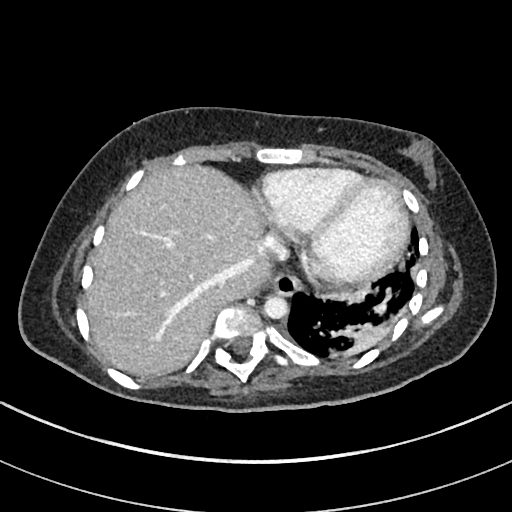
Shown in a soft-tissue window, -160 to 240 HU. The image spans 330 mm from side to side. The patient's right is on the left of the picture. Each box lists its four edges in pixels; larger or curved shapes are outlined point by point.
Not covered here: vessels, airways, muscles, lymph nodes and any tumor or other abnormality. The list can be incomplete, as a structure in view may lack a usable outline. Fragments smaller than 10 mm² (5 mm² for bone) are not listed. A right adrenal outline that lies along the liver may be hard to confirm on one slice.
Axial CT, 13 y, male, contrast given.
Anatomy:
- Liver: outline (190, 165) (217, 170) (247, 192) (262, 224) (261, 247) (271, 258) (273, 269) (268, 279) (257, 288) (227, 302) (217, 311) (199, 347) (181, 367) (160, 375) (130, 373) (104, 356) (92, 332) (88, 297) (94, 277) (94, 259) (114, 209) (130, 191) (158, 172)
- Vertebral canal: left=232, top=337, right=251, bottom=354
- Heart: outline (300, 165) (356, 169) (382, 178) (398, 190) (407, 208) (409, 231) (404, 250) (393, 267) (365, 285) (324, 290) (313, 285) (282, 257) (264, 224) (252, 185) (266, 171)
- Esophagus: left=274, top=273, right=296, bottom=295
- Left lung: outline (299, 292) (311, 294) (324, 301) (336, 301) (348, 305) (359, 304) (369, 299) (374, 300) (372, 309) (379, 320) (377, 323) (348, 324) (332, 330) (330, 332) (332, 337) (346, 338) (349, 345) (341, 350) (333, 349) (325, 356) (316, 355) (298, 344) (288, 331) (291, 300); left=377, top=272, right=413, bottom=312; left=412, top=234, right=416, bottom=243
- Bone: left=77, top=309, right=88, bottom=339; left=82, top=266, right=92, bottom=288; left=93, top=226, right=104, bottom=245; outline (109, 369) (113, 369) (127, 376) (138, 387) (131, 388) (123, 386) (109, 374); left=126, top=171, right=143, bottom=189; left=174, top=156, right=185, bottom=164; outline (205, 340) (209, 340) (207, 352) (198, 364) (191, 371) (188, 372) (188, 367) (200, 351) (202, 343); left=213, top=308, right=243, bottom=338; outline (258, 332) (263, 332) (265, 334) (264, 343) (267, 348) (267, 351) (247, 375) (245, 381) (242, 381) (235, 373) (217, 362) (216, 350) (219, 348) (227, 353) (230, 356) (228, 360) (230, 363) (247, 363) (253, 358) (253, 356) (250, 354) (250, 350) (253, 345) (253, 336) (255, 333); left=257, top=149, right=301, bottom=163; outline (267, 328) (273, 328) (285, 340) (305, 352) (311, 354) (317, 359) (318, 362) (313, 365) (303, 365) (296, 363) (283, 349) (277, 346) (270, 339) (270, 335) (266, 331); left=354, top=349, right=378, bottom=368; left=392, top=318, right=407, bottom=339; left=403, top=190, right=418, bottom=211; left=409, top=294, right=422, bottom=313; left=416, top=270, right=426, bottom=287; left=419, top=238, right=428, bottom=254; left=422, top=308, right=442, bottom=323
- Body surface (skin): outline (195, 106) (352, 118) (409, 130) (432, 141) (456, 169) (469, 191) (487, 229) (495, 258) (493, 308) (470, 347) (452, 363) (385, 395) (346, 405) (239, 414) (177, 409) (124, 399) (86, 383) (34, 352) (20, 333) (18, 307) (28, 269) (59, 201) (89, 160) (122, 130) (159, 112)